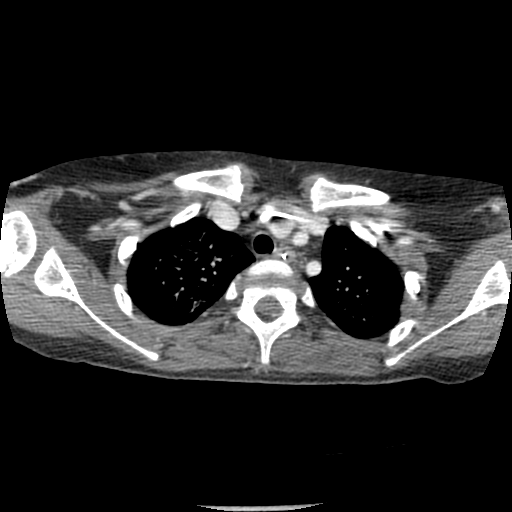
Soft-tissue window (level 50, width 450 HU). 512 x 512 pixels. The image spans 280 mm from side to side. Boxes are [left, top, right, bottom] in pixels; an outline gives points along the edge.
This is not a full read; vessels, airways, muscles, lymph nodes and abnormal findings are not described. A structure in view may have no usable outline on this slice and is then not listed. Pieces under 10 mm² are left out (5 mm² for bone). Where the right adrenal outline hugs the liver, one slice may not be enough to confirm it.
Pediatric CT, axial slice, 12-year-old boy, with intravenous and oral contrast.
Outlined structures:
Spinal canal: [257, 296, 279, 316]
Right lung: outline 193,218 205,218 221,230 237,235 254,259 194,319 180,324 162,323 149,316 132,299 128,268 139,244 157,232 175,228 with a hole 215,255 222,260 213,268 209,263
Left lung: outline 332,226 346,227 380,252 395,266 403,282 397,321 379,335 368,338 350,335 319,307 314,297 309,280 322,270 324,235
Esophagus: [280, 250, 290, 261]
Skeleton: [0, 210, 36, 277]; outline 52,247 65,269 69,271 68,273 73,280 83,303 91,312 107,326 126,339 141,348 156,353 156,359 148,357 113,335 77,302 62,296 46,295 38,288 34,282 33,276 44,255; outline 116,284 120,284 123,287 123,290 130,299 130,316 125,313 118,305 114,291 114,287; outline 134,236 137,236 138,238 138,240 135,243 135,249 123,259 124,263 121,263 118,257 119,247 125,238; [170, 203, 199, 225]; [175, 165, 243, 201]; [226, 283, 236, 299]; outline 255,287 262,289 280,287 289,290 296,297 295,314 298,321 294,326 283,331 272,342 266,363 263,363 261,360 262,354 259,338 237,315 241,309 244,291 248,288 with a hole 265,295 273,295 284,309 283,313 278,318 268,323 263,322 253,311 255,303; [250, 260, 291, 275]; [302, 288, 313, 305]; outline 321,177 334,184 357,185 378,190 388,197 385,202 378,205 364,204 330,206 314,211 310,191 318,178; [350, 221, 379, 245]; [386, 352, 404, 365]; outline 405,320 412,320 416,323 412,325 409,332 402,339 392,346 390,346 389,343 391,331; [404, 271, 421, 299]; outline 499,260 504,265 508,279 508,291 505,303 494,303 481,309 478,312 445,327 407,351 421,339 459,316 467,307 486,273
Outer skin contour: outline 190,150 242,151 285,159 336,162 469,178 496,186 510,211 510,302 482,371 459,383 416,379 369,385 286,385 170,379 53,359 19,342 1,301 0,282 1,209 12,186 25,176 70,160